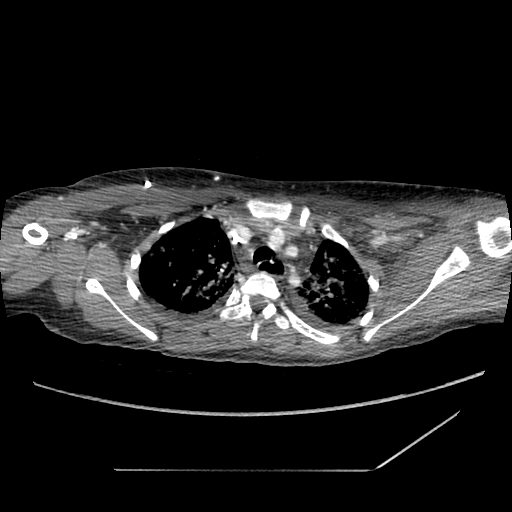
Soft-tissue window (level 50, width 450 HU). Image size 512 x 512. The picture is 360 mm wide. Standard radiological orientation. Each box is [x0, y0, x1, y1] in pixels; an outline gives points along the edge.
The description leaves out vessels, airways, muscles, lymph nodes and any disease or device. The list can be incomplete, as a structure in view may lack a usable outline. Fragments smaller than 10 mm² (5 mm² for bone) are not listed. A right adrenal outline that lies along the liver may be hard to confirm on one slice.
Axial CT image, 15 y, girl, IV contrast given.
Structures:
- Spinal canal: [250, 296, 264, 309]
- Right lung: outline 200,216 216,219 229,241 233,255 232,283 210,306 185,313 167,308 147,295 140,283 139,269 142,257 157,240
- Left lung: [309, 292, 319, 300]; outline 325,240 335,242 347,250 359,267 368,288 364,307 354,317 342,323 322,318 312,307 321,298 332,296 330,290 332,281 329,278 321,280 310,270 314,256 320,244
- Esophagus: outline 272,258 278,258 284,263 286,271 283,277 277,278 267,273 261,272 257,269 257,264 259,262
- Bones: outline 30,223 36,223 45,228 47,231 48,235 41,244 31,244 22,235 23,228; outline 90,278 95,278 99,282 111,300 125,315 137,324 151,331 156,336 156,339 153,340 149,338 138,329 124,317 104,296 99,293 90,292 85,286 86,282; [126, 275, 139, 299]; [130, 254, 140, 269]; [158, 222, 173, 233]; outline 261,273 273,279 279,293 278,296 273,299 261,293 249,294 248,301 251,309 249,317 243,315 240,318 235,318 234,316 237,314 233,309 229,311 227,315 228,316 226,318 222,317 220,315 223,310 241,303 243,294 240,288 243,284 251,276; [226, 289, 240, 305]; outline 251,200 260,200 263,202 271,202 275,204 288,203 291,205 291,209 288,216 284,220 279,220 274,217 258,218 252,214 248,206 248,203; [251, 324, 258, 340]; outline 269,303 273,304 275,312 277,314 287,320 288,326 286,328 284,329 280,327 274,321 273,316 270,316 268,318 264,316 262,312; outline 285,310 290,311 310,327 321,332 337,336 338,339 331,344 324,344 303,334 292,326; [299, 208, 309, 226]; outline 325,225 329,225 347,243 347,247 338,241 325,236 322,232 322,228; [360, 311, 372, 325]; outline 457,246 468,257 469,263 466,267 440,282 409,309 397,317 382,324 368,340 364,339 364,336 368,330 388,320 413,303 428,288 435,274 435,271 451,255; [368, 276, 378, 291]; outline 497,217 504,217 508,220 508,238 510,240 510,250 505,253 503,255 504,256 492,257 484,252 481,248 477,223 479,221 490,223
- Skin surface: outline 155,167 201,168 264,180 377,180 493,192 502,198 510,215 511,282 503,315 492,323 450,331 418,345 346,363 306,367 185,359 147,349 80,343 54,333 33,315 13,313 7,308 1,294 0,229 2,213 11,198 28,190 64,186 106,172